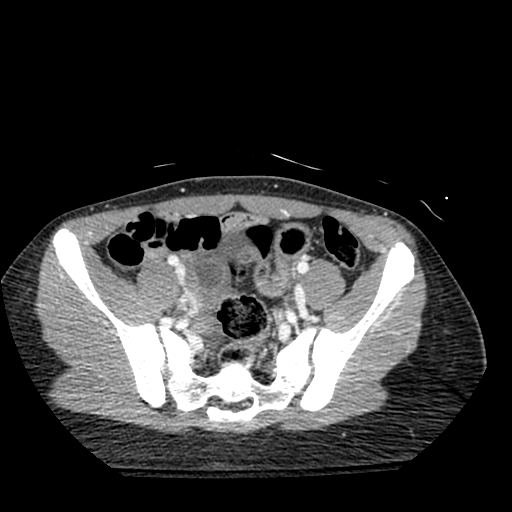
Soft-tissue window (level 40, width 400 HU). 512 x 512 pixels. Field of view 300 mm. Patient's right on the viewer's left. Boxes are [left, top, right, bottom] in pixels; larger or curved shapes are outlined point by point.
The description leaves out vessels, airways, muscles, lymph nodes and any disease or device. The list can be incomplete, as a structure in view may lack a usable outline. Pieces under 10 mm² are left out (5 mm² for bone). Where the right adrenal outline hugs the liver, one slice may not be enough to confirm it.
Axial CT image, girl, 13 years old, contrast-enhanced.
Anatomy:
The small intestine is at outline 145,210 186,218 219,216 229,211 246,211 264,214 270,220 250,224 240,231 226,231 215,249 199,251 185,259 179,253 169,252 162,259 147,261 144,246 122,229 131,218. Large intestine: outline 116,231 122,231 126,233 143,247 145,251 145,258 143,263 139,267 133,270 121,269 116,266 110,259 107,252 106,243 108,238; outline 291,221 309,225 313,232 312,241 309,250 291,262 289,288 270,311 268,339 259,346 227,340 219,333 213,316 223,297 233,288 228,260 235,260 242,247 252,243 244,232 249,226 266,223 276,231 282,223; outline 328,214 340,220 355,235 359,242 360,259 357,266 352,270 347,269 338,263 326,252 321,222 322,218. Urinary bladder: outline 227,233 242,233 251,242 243,244 240,247 237,255 233,259 224,256 219,251 220,242 223,236. Rectum at outline 222,344 238,346 251,345 256,348 256,353 252,358 247,360 225,360 219,363 216,356 216,351. Uterus and cervix: outline 203,317 210,318 214,324 214,334 210,337 200,335 193,331 190,327 194,319. Gonads (ovaries) at outline 210,252 218,253 227,262 231,288 221,298 217,309 213,313 203,315 200,312 197,297 191,292 186,283 185,263 189,257 195,254; [288, 298, 295, 308]. Bones: outline 64,228 78,241 92,285 114,316 127,325 151,324 162,345 159,327 168,326 190,346 193,352 189,364 191,371 203,378 217,375 230,364 249,364 246,369 253,380 262,386 271,385 276,378 277,355 298,333 314,328 314,340 322,328 343,333 365,315 376,296 388,254 398,242 404,244 414,258 413,277 366,330 342,368 330,400 323,407 312,411 300,405 314,377 313,340 307,358 310,372 284,408 264,409 249,421 214,421 208,416 208,408 235,413 250,408 254,399 247,396 237,401 226,401 213,394 200,407 188,411 179,409 168,387 172,374 166,355 160,371 165,401 159,406 146,401 137,390 115,326 86,297 59,262 53,238. Skin surface: outline 232,175 294,178 372,202 404,216 429,239 467,297 483,335 485,369 445,428 397,468 307,477 131,477 111,467 84,446 56,416 34,384 10,328 1,279 37,232 57,216 87,204 185,178.